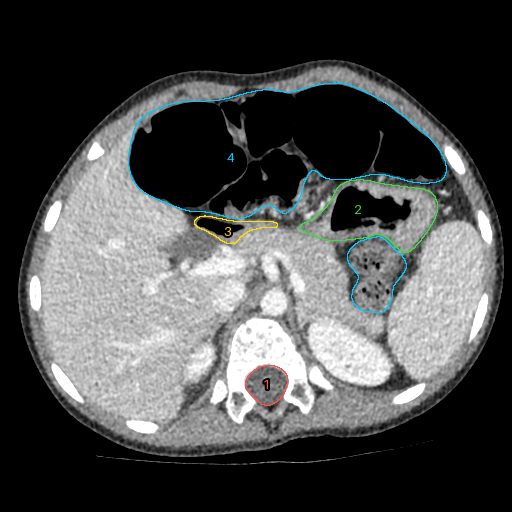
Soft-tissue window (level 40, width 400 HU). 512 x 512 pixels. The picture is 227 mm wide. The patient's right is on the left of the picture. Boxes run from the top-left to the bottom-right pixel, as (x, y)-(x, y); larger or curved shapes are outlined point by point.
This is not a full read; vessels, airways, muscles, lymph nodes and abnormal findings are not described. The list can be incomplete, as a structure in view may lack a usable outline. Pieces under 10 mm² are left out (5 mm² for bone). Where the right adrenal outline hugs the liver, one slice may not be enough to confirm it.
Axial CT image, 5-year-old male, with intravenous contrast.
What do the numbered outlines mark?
1: spinal canal
2: stomach
3: duodenum
4: large intestine
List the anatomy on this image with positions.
Spinal canal: (245, 365)-(287, 405)
Liver: outline (131, 124) (126, 168) (132, 185) (149, 198) (175, 209) (184, 219) (181, 229) (158, 242) (157, 253) (181, 272) (218, 278) (211, 290) (211, 299) (219, 315) (212, 328) (193, 344) (181, 361) (182, 401) (175, 417) (166, 423) (127, 419) (91, 400) (56, 362) (42, 320) (44, 268) (62, 210) (82, 176); about 61.5 cm² on this slice
Gallbladder: (158, 227)-(218, 263); about 3.2 cm² on this slice
Spleen: outline (450, 220) (467, 222) (480, 235) (485, 255) (485, 283) (467, 335) (457, 352) (435, 376) (416, 381) (401, 367) (390, 349) (388, 315) (393, 301) (414, 272) (427, 235); about 21.0 cm² on this slice
Stomach: outline (356, 179) (422, 188) (435, 196) (435, 218) (414, 248) (403, 252) (381, 234) (326, 240) (299, 228) (327, 205) (340, 184); about 12.9 cm² on this slice
Pancreas: outline (261, 229) (302, 234) (325, 243) (345, 271) (347, 300) (360, 312) (382, 315) (385, 321) (384, 332) (376, 338) (342, 321) (330, 318) (310, 320) (301, 304) (306, 282) (293, 261) (279, 251) (238, 245) (246, 234); about 10.6 cm² on this slice
Duodenum: outline (204, 215) (234, 221) (273, 221) (277, 223) (277, 226) (253, 229) (241, 236) (235, 243) (226, 243) (207, 231) (197, 227) (194, 224) (194, 220) (197, 217); about 2.4 cm² on this slice
Large intestine: outline (334, 82) (349, 84) (379, 98) (422, 130) (443, 155) (446, 165) (444, 177) (429, 183) (384, 174) (329, 179) (312, 170) (297, 203) (288, 212) (282, 213) (265, 205) (243, 218) (181, 209) (146, 194) (132, 180) (128, 153) (134, 128) (143, 116) (157, 108) (180, 101) (218, 100) (262, 89) (289, 92); outline (376, 236) (385, 239) (402, 255) (406, 263) (404, 272) (393, 286) (391, 300) (382, 312) (363, 311) (353, 303) (351, 294) (358, 276) (347, 260) (347, 253) (355, 243); about 64.2 cm² on this slice
Right adrenal gland: (208, 316)-(226, 338)
Left adrenal gland: (296, 303)-(308, 339)
Right kidney: (181, 339)-(216, 384); about 2.2 cm² on this slice
Left kidney: outline (318, 320) (344, 324) (376, 342) (388, 353) (393, 363) (389, 376) (378, 385) (357, 385) (344, 381) (327, 370) (312, 353) (307, 339) (309, 326); about 7.6 cm² on this slice
Skeleton: (29, 276)-(41, 310); (44, 201)-(61, 231); outline (52, 364) (58, 366) (67, 376) (74, 385) (83, 401) (78, 401) (73, 398) (58, 383) (52, 371); (88, 142)-(104, 159); (126, 420)-(157, 433); outline (252, 318) (277, 322) (291, 339) (295, 351) (305, 365) (306, 383) (313, 396) (306, 413) (284, 399) (288, 377) (281, 368) (269, 363) (257, 365) (244, 378) (244, 387) (255, 403) (243, 415) (241, 422) (235, 421) (228, 412) (227, 392) (219, 401) (211, 401) (218, 380) (228, 388) (229, 349) (235, 331); (309, 366)-(332, 389); (393, 383)-(424, 404); (445, 146)-(464, 173); (470, 294)-(487, 339); (477, 211)-(492, 243)
Outer skin contour: outline (320, 60) (353, 63) (392, 81) (457, 139) (477, 167) (497, 214) (503, 246) (501, 295) (491, 330) (479, 355) (464, 377) (439, 402) (400, 425) (372, 435) (310, 437) (262, 451) (207, 457) (152, 455) (110, 441) (81, 423) (60, 404) (42, 378) (24, 336) (18, 303) (19, 274) (26, 241) (44, 196) (84, 138) (118, 105) (156, 80) (189, 71) (264, 73)